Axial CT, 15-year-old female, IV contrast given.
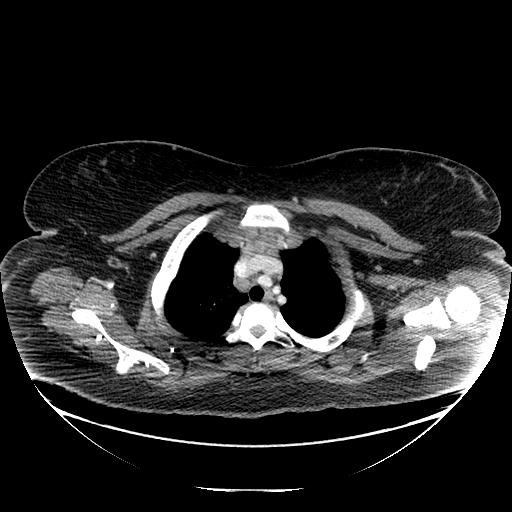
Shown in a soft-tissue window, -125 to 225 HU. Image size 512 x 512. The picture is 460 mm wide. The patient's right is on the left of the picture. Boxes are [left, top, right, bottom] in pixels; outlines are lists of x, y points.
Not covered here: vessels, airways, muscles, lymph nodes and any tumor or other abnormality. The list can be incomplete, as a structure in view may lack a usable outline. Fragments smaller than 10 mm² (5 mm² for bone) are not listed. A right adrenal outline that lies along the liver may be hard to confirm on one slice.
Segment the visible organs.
Spinal canal at [249, 324, 265, 337]. The right lung is at outline 203,234 209,234 237,251 232,264 232,285 239,293 247,296 247,301 234,311 227,329 212,339 198,339 177,329 165,312 167,294 181,269 185,254. Left lung at outline 309,240 317,240 320,243 325,252 324,259 336,275 343,294 339,321 327,333 317,336 297,331 281,311 288,299 281,286 285,274 283,253 295,250. The right breast is at outline 121,140 183,146 245,166 247,172 223,187 173,195 136,220 105,229 43,232 26,221 22,214 25,195 34,177 48,162 74,148. Left breast: outline 358,147 416,150 466,165 477,172 495,193 501,214 498,227 490,234 476,236 417,233 319,191 298,175 299,165 309,158. The bones are at outline 76,309 88,309 93,311 100,320 100,323 106,333 113,340 127,348 143,352 162,361 167,364 168,372 165,373 161,371 151,363 147,366 141,359 139,359 137,363 134,362 125,372 119,372 116,368 120,359 117,349 97,328 86,323 81,324 77,322 72,316 72,313; outline 212,213 214,216 185,248 176,273 170,281 161,305 157,311 152,302 152,284 161,268 167,252 179,233 184,228 196,219; outline 356,291 362,296 364,309 354,321 348,336 330,350 319,351 310,348 297,341 287,331 281,329 280,331 283,335 276,334 273,339 267,340 259,349 255,349 248,341 239,337 231,341 227,339 228,334 233,333 240,326 233,323 236,315 239,313 242,316 244,311 255,303 265,305 275,317 276,313 279,312 284,321 303,338 307,340 322,338 334,331 354,313 with a hole 257,324 263,326 266,330 259,338 256,338 250,332 250,329; [242, 205, 288, 230]; [285, 344, 290, 347]; outline 458,286 467,287 480,300 480,312 467,329 462,328 465,328 465,325 457,328 459,325 458,323 449,315 448,319 451,326 448,328 441,328 431,324 421,327 415,325 409,326 405,323 404,316 408,312 428,305 435,297 440,300 442,307 445,309 446,306 444,303 448,294; [414, 335, 435, 369]. Skin surface: outline 118,140 168,142 249,166 280,166 351,148 380,147 435,154 471,168 497,196 501,215 494,237 511,264 510,293 488,363 473,385 448,406 439,420 428,425 422,419 435,405 433,403 324,409 234,419 124,411 38,383 27,371 11,330 1,290 0,260 30,233 21,212 29,186 46,163 58,154 81,146.